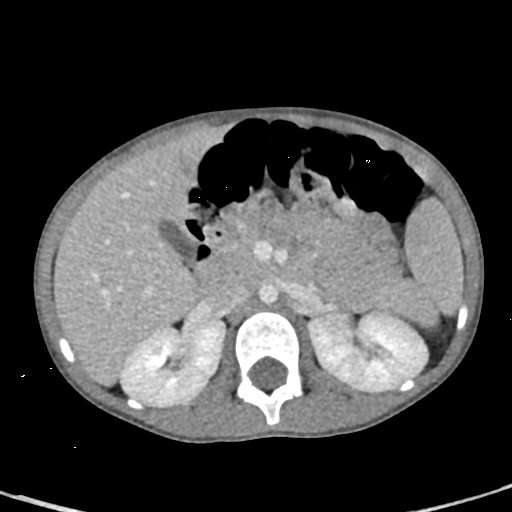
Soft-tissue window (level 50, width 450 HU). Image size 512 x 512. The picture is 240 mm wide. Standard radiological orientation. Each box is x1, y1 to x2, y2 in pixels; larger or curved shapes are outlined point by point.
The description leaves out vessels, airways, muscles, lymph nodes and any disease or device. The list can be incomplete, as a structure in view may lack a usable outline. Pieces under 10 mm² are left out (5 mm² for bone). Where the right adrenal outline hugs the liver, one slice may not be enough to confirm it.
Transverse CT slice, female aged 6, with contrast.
Structures:
Liver at outline [225, 124, 229, 126, 194, 161, 177, 217, 160, 216, 154, 224, 157, 233, 192, 276, 193, 303, 178, 319, 142, 336, 124, 356, 115, 382, 108, 386, 100, 385, 88, 376, 81, 365, 56, 308, 54, 268, 64, 232, 88, 193, 113, 168, 163, 142]. The right kidney is at outline [214, 319, 222, 320, 226, 327, 219, 361, 215, 372, 194, 397, 177, 405, 157, 407, 142, 403, 122, 390, 119, 375, 123, 361, 139, 340, 164, 326, 175, 328, 185, 335]. Gallbladder at outline [160, 218, 169, 218, 176, 222, 181, 228, 195, 251, 194, 257, 190, 262, 185, 262, 160, 234, 157, 229, 157, 222]. Large intestine at outline [255, 115, 367, 134, 406, 155, 426, 181, 427, 188, 407, 216, 399, 244, 378, 241, 363, 227, 330, 210, 298, 210, 264, 199, 256, 200, 237, 214, 232, 236, 213, 250, 196, 290, 196, 279, 189, 265, 196, 258, 197, 251, 179, 218, 192, 171, 201, 154, 235, 122]; x1=441 y1=314 x2=448 y2=325. Duodenum: outline [231, 240, 237, 240, 242, 243, 242, 245, 233, 255, 231, 261, 233, 277, 237, 283, 212, 295, 203, 296, 200, 293, 200, 288, 208, 262, 220, 246]. The pancreas is at x1=233 y1=248 x2=264 y2=281. The small intestine is at outline [258, 201, 289, 211, 331, 212, 359, 227, 373, 241, 400, 247, 408, 274, 395, 279, 377, 296, 377, 307, 360, 313, 341, 307, 322, 297, 312, 287, 283, 275, 282, 269, 289, 259, 289, 252, 283, 245, 237, 236, 238, 216]. The spinal canal is at x1=251 y1=356 x2=284 y2=388. Left kidney: outline [377, 309, 409, 323, 425, 342, 428, 358, 419, 372, 403, 385, 384, 392, 367, 393, 340, 381, 321, 366, 307, 323, 322, 314, 347, 313, 351, 316, 356, 345, 376, 358, 385, 358, 391, 353, 357, 327, 362, 316]. Spleen at outline [426, 196, 436, 198, 447, 209, 463, 264, 463, 292, 459, 307, 453, 317, 440, 311, 439, 326, 435, 331, 387, 311, 378, 302, 393, 284, 414, 277, 404, 250, 404, 233, 413, 210]. Bones: x1=60 y1=339 x2=73 y2=361; x1=128 y1=399 x2=141 y2=408; outline [260, 312, 271, 312, 285, 318, 295, 333, 298, 345, 297, 369, 301, 393, 281, 404, 279, 420, 273, 424, 267, 422, 265, 414, 257, 405, 245, 401, 238, 395, 242, 381, 236, 355, 238, 331, 246, 320] with a hole [265, 355, 278, 359, 288, 368, 286, 383, 270, 396, 254, 387, 246, 375, 251, 365]; x1=400 y1=381 x2=413 y2=390; x1=458 y1=307 x2=466 y2=328. The skin surface is at outline [290, 107, 342, 112, 389, 128, 433, 155, 457, 182, 478, 227, 484, 268, 479, 320, 458, 365, 432, 391, 395, 415, 358, 431, 326, 437, 185, 442, 147, 431, 88, 401, 67, 382, 52, 360, 40, 330, 34, 301, 36, 250, 46, 220, 59, 198, 105, 154, 165, 122, 216, 110, 258, 111].